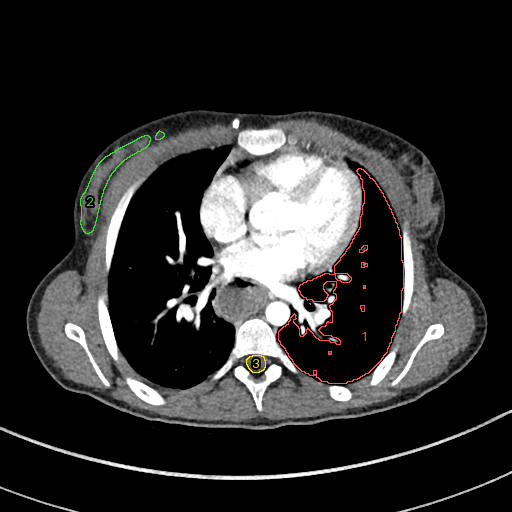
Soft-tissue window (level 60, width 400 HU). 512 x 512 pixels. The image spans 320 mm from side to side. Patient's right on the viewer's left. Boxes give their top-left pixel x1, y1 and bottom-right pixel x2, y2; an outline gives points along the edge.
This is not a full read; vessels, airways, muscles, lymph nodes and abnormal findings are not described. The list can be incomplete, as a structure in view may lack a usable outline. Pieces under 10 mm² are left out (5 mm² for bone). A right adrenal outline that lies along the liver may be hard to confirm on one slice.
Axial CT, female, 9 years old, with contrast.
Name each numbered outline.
1: left lung
2: right breast
3: spinal canal
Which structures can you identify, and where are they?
Right breast: outline [144, 135, 150, 137, 149, 144, 125, 159, 111, 174, 103, 190, 93, 230, 89, 233, 85, 233, 80, 224, 80, 198, 85, 191, 96, 166, 105, 156]; x1=155 y1=130 x2=164 y2=139
Right lung: outline [225, 146, 229, 152, 203, 189, 197, 210, 199, 227, 211, 247, 211, 254, 199, 255, 195, 265, 210, 270, 207, 280, 195, 290, 191, 289, 190, 282, 184, 281, 179, 294, 167, 299, 153, 318, 131, 321, 153, 326, 149, 343, 152, 346, 159, 321, 172, 309, 177, 324, 183, 320, 198, 332, 202, 325, 202, 311, 208, 306, 212, 311, 209, 317, 213, 324, 222, 320, 233, 327, 233, 344, 226, 359, 198, 383, 189, 387, 163, 385, 144, 376, 130, 364, 114, 332, 110, 316, 110, 271, 116, 243, 130, 203, 157, 171, 178, 158, 204, 151, 213, 152] with a hole [174, 208, 179, 208, 182, 213, 186, 247, 192, 248, 184, 258, 185, 268, 170, 266, 163, 259, 165, 253, 177, 257] with a hole [191, 266, 196, 270, 195, 282, 185, 275]
Heart: outline [292, 153, 327, 156, 348, 167, 357, 178, 360, 207, 349, 243, 333, 263, 299, 279, 271, 281, 229, 270, 216, 253, 202, 224, 201, 206, 206, 191, 214, 182, 256, 162]
Esophagus: x1=213 y1=276 x2=267 y2=322
Spinal canal: x1=246 y1=355 x2=265 y2=372
Left lung: outline [358, 168, 375, 181, 399, 229, 403, 262, 401, 312, 387, 352, 368, 373, 346, 383, 328, 383, 301, 371, 293, 363, 278, 340, 278, 331, 294, 313, 296, 318, 293, 321, 301, 336, 307, 327, 320, 340, 340, 343, 337, 338, 323, 335, 318, 330, 327, 321, 332, 321, 329, 305, 336, 298, 333, 293, 336, 282, 327, 281, 323, 285, 328, 294, 324, 301, 307, 300, 298, 287, 324, 273, 333, 274, 334, 265, 358, 230, 364, 202] with a hole [336, 273, 346, 273, 351, 279, 342, 282, 335, 277]
Left breast: outline [405, 152, 414, 152, 421, 157, 428, 165, 434, 179, 439, 209, 435, 225, 430, 234, 425, 237, 421, 237, 418, 234, 414, 199, 400, 166, 401, 156]
Skeleton: outline [68, 323, 74, 324, 82, 329, 85, 336, 87, 350, 103, 376, 107, 380, 109, 384, 108, 385, 106, 385, 100, 379, 90, 361, 90, 358, 86, 350, 82, 345, 66, 335, 65, 326]; outline [101, 299, 103, 300, 111, 323, 117, 353, 116, 359, 108, 351, 102, 335, 98, 314, 98, 302]; outline [130, 189, 132, 189, 131, 195, 119, 223, 108, 266, 106, 264, 106, 237, 108, 228, 118, 205]; outline [128, 378, 141, 382, 154, 390, 161, 397, 163, 403, 156, 405, 144, 401, 136, 395, 131, 389, 127, 382]; outline [230, 360, 231, 364, 228, 369, 220, 376, 215, 377, 218, 372]; outline [256, 318, 265, 322, 270, 328, 276, 345, 281, 353, 292, 364, 295, 370, 294, 371, 290, 369, 278, 356, 265, 355, 262, 353, 247, 353, 237, 357, 233, 353, 233, 350, 236, 347, 237, 331, 240, 326, 248, 320, 253, 320]; outline [273, 364, 279, 366, 281, 369, 280, 373, 277, 378, 271, 381, 265, 387, 261, 397, 261, 409, 259, 409, 249, 388, 235, 375, 235, 369, 238, 366, 243, 367, 248, 372, 247, 378, 255, 384, 258, 384, 265, 381, 265, 372]; x1=238 y1=130 x2=285 y2=154; x1=330 y1=386 x2=351 y2=401; outline [392, 352, 394, 353, 394, 359, 390, 368, 383, 378, 373, 385, 371, 381, 376, 368]; outline [434, 324, 441, 324, 444, 332, 438, 338, 426, 341, 419, 348, 413, 358, 409, 369, 401, 379, 396, 384, 393, 385, 392, 382, 404, 369, 413, 351, 425, 335, 427, 329]; x1=404 y1=233 x2=413 y2=311
Outer skin contour: outline [187, 110, 263, 114, 307, 110, 331, 112, 379, 126, 418, 148, 433, 166, 443, 192, 445, 216, 439, 253, 446, 265, 474, 290, 485, 309, 485, 336, 468, 363, 432, 392, 384, 413, 313, 425, 255, 430, 187, 427, 146, 421, 61, 385, 34, 351, 26, 318, 34, 291, 72, 244, 74, 201, 80, 182, 96, 157, 114, 140, 141, 124]